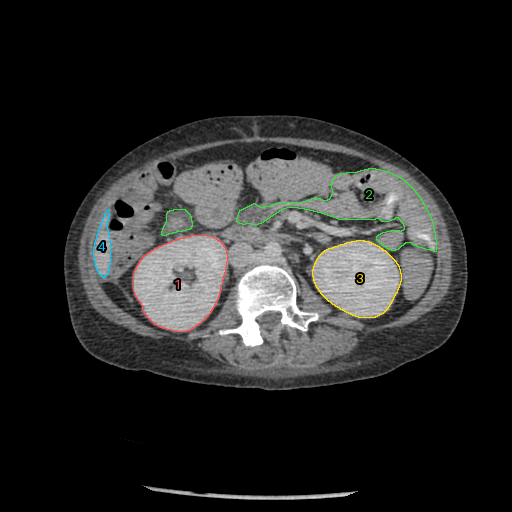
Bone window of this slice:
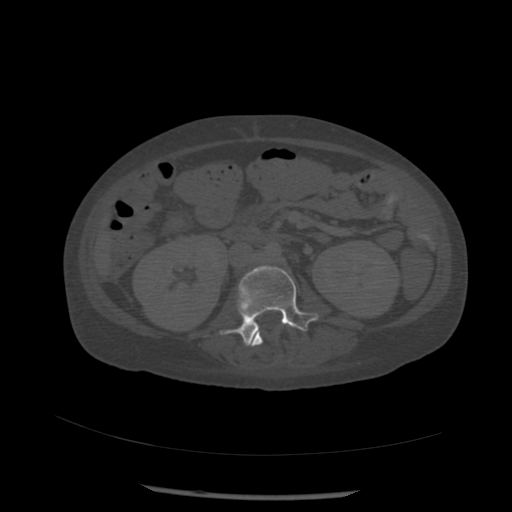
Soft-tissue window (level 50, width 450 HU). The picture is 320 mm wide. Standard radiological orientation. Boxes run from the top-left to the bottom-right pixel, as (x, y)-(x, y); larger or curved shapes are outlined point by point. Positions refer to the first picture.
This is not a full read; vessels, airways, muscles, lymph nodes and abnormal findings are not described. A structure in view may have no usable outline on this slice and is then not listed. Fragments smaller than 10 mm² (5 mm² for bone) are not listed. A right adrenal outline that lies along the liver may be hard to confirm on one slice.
Transverse CT slice, 12-year-old male, with intravenous and oral contrast.
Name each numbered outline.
1: right kidney
2: small intestine
3: left kidney
4: liver
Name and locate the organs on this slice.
Liver: (93, 209)-(110, 277); 3.3 cm²
Duodenum: outline (231, 226) (247, 226) (259, 230) (269, 231) (294, 240) (289, 242) (282, 242) (273, 240) (233, 239) (223, 235) (224, 231); 2.8 cm²
Small intestine: (161, 209)-(192, 235); outline (368, 168) (390, 172) (415, 190) (431, 217) (436, 251) (410, 242) (395, 250) (381, 244) (376, 239) (378, 234) (404, 228) (397, 217) (389, 221) (378, 218) (338, 219) (308, 209) (287, 207) (258, 224) (236, 221) (239, 210) (253, 203) (264, 207) (278, 202) (302, 202) (314, 197) (326, 200) (332, 193) (330, 184) (335, 175); 28.8 cm²
Large intestine: outline (269, 146) (288, 146) (316, 163) (334, 166) (328, 184) (329, 193) (266, 201) (246, 180) (232, 220) (223, 227) (214, 228) (198, 221) (194, 208) (173, 191) (171, 184) (164, 186) (160, 183) (155, 200) (161, 207) (155, 213) (155, 219) (144, 225) (144, 229) (153, 234) (155, 243) (120, 278) (108, 280) (114, 252) (109, 228) (112, 204) (146, 165) (159, 159) (169, 159) (178, 173) (211, 161) (228, 160) (243, 165) (259, 150); (401, 247)-(432, 300); 49.9 cm²
Right kidney: outline (191, 235) (212, 236) (225, 247) (227, 261) (221, 289) (212, 310) (200, 323) (186, 331) (166, 329) (154, 324) (143, 312) (133, 291) (134, 270) (142, 257) (154, 248); 27.3 cm²
Left kidney: outline (356, 240) (371, 242) (385, 250) (396, 261) (401, 273) (399, 287) (391, 303) (383, 313) (375, 317) (358, 317) (335, 306) (320, 293) (312, 276) (314, 263) (324, 250); 20.5 cm²
Bones: outline (261, 265) (275, 266) (284, 270) (295, 285) (297, 308) (309, 315) (317, 314) (317, 319) (310, 321) (304, 331) (283, 324) (281, 322) (282, 313) (279, 310) (266, 310) (254, 319) (259, 326) (262, 342) (252, 346) (246, 345) (239, 333) (221, 334) (220, 331) (235, 329) (242, 324) (243, 319) (238, 310) (238, 285) (249, 271)
Skin surface: outline (273, 114) (330, 122) (376, 140) (405, 158) (440, 191) (457, 218) (467, 257) (465, 300) (451, 334) (431, 352) (382, 375) (294, 389) (194, 383) (117, 367) (92, 355) (74, 331) (64, 279) (68, 231) (89, 191) (131, 150) (178, 126) (220, 116)